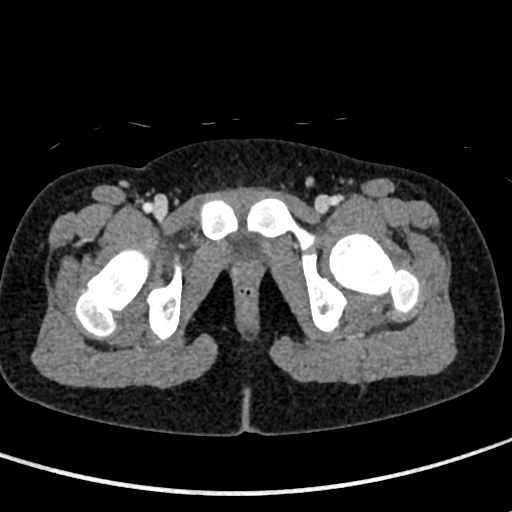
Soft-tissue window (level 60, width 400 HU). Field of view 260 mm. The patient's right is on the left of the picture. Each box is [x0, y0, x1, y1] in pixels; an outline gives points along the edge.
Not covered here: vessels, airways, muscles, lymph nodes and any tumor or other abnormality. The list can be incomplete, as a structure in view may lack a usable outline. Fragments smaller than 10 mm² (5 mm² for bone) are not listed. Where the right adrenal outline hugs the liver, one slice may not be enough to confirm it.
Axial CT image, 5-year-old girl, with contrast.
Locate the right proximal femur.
Outline 129,249 139,250 148,259 147,277 128,303 112,311 114,321 112,332 107,335 93,333 83,325 78,316 76,311 78,298 86,284 110,260.
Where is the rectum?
At [237, 283, 255, 300].
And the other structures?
Urinary bladder: outline 239,231 253,231 260,234 263,241 263,249 256,259 240,259 234,256 228,249 224,241 225,238 230,234
Left proximal femur: outline 354,233 366,234 373,238 396,270 406,269 418,279 417,298 409,311 405,313 397,310 390,292 366,293 348,288 334,278 329,263 332,248 338,240
Other bones: outline 176,272 179,272 181,275 179,318 175,330 167,337 161,337 152,329 150,325 150,307 148,298 152,291 165,287 172,280; outline 216,200 225,203 232,210 237,225 234,230 222,237 218,239 212,239 207,236 203,230 202,210 207,203; outline 271,198 282,202 295,224 311,236 312,241 308,246 302,246 297,236 290,230 278,235 268,236 255,231 248,226 248,216 252,207 262,200; outline 307,255 312,255 315,258 315,267 318,274 338,289 345,300 345,304 336,325 328,331 318,327 312,317 308,287 302,263 303,258
Outer skin contour: outline 216,138 274,138 302,142 363,160 415,170 452,190 467,207 485,239 499,285 505,333 499,359 489,376 479,386 455,399 368,425 285,437 241,435 223,438 162,435 95,423 32,403 3,383 0,375 1,259 20,219 37,194 56,178 79,168 99,164 141,164 181,146